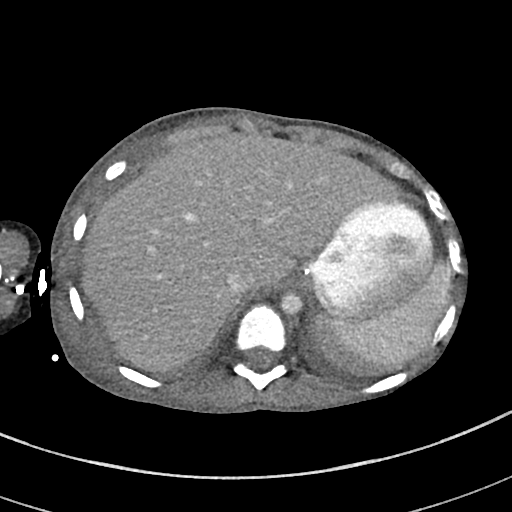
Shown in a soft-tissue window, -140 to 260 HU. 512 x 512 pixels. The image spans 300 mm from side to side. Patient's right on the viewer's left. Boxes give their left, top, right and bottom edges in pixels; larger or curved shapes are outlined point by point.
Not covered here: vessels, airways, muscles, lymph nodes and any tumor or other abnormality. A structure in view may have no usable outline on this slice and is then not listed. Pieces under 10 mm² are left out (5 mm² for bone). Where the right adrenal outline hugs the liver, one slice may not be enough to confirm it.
Transverse CT slice, female, 10 years old, contrast given.
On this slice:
[{"structure": "liver", "location": ["outline (232, 135) (300, 141) (333, 150) (378, 171) (399, 189) (400, 194) (391, 199) (367, 199) (353, 206) (329, 230) (317, 248) (300, 258) (288, 273) (246, 293) (233, 307) (211, 344) (191, 362) (161, 373) (135, 367) (118, 354) (84, 292) (82, 258) (89, 230) (105, 203) (164, 153) (196, 140)"], "area": "about 147.8 cm² on this slice"},
{"structure": "spinal canal", "location": ["left=244, top=346, right=274, bottom=369"]},
{"structure": "esophagus", "location": ["left=297, top=263, right=311, bottom=276"]},
{"structure": "stomach", "location": ["outline (399, 199) (415, 206) (431, 231) (435, 254) (426, 277) (412, 295) (384, 313) (359, 320) (344, 320) (331, 315) (314, 293) (310, 282) (313, 270) (308, 261) (355, 207) (369, 200)"], "area": "about 38.9 cm² on this slice"},
{"structure": "spleen", "location": ["outline (439, 256) (444, 258) (448, 267) (449, 298) (430, 344) (420, 355) (380, 376) (350, 373) (322, 356) (311, 332) (315, 314) (341, 322) (359, 322) (383, 316) (401, 306) (422, 287)"], "area": "about 26.4 cm² on this slice"},
{"structure": "skeleton", "location": ["left=70, top=288, right=83, bottom=318", "left=74, top=215, right=86, bottom=239", "left=106, top=162, right=125, bottom=179", "outline (121, 367) (125, 367) (136, 371) (158, 382) (159, 385) (150, 387) (135, 382) (122, 374) (119, 370)", "outline (239, 364) (257, 374) (267, 373) (279, 365) (282, 365) (285, 371) (279, 377) (272, 379) (261, 389) (258, 389) (248, 378) (240, 375) (235, 371) (234, 368)", "left=238, top=306, right=284, bottom=350", "outline (401, 373) (405, 374) (405, 377) (398, 384) (380, 391) (366, 391) (366, 389) (376, 383) (390, 376) (394, 376)", "left=426, top=191, right=445, bottom=219", "outline (451, 306) (453, 306) (454, 308) (454, 317) (451, 325) (440, 338) (436, 338) (434, 341) (436, 331)", "left=449, top=241, right=460, bottom=271"]},
{"structure": "outer skin contour", "location": ["outline (207, 107) (242, 108) (321, 120) (358, 130) (402, 155) (436, 189) (459, 230) (467, 258) (468, 283) (453, 335) (427, 370) (386, 396) (333, 409) (302, 413) (197, 413) (125, 399) (90, 382) (62, 356) (48, 308) (41, 297) (36, 299) (20, 324) (1, 333) (1, 220) (19, 222) (43, 240) (48, 239) (75, 186) (115, 144) (152, 120) (174, 112)"]}]